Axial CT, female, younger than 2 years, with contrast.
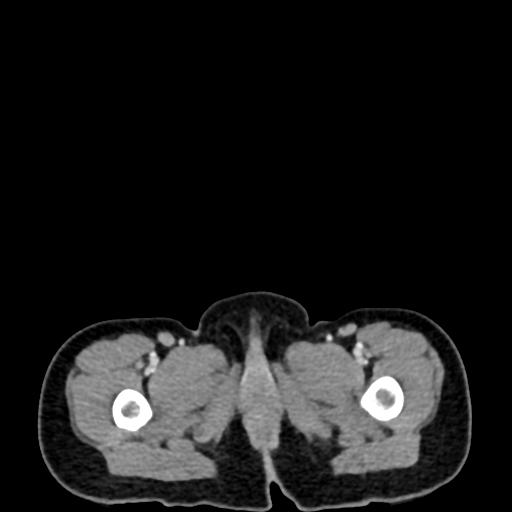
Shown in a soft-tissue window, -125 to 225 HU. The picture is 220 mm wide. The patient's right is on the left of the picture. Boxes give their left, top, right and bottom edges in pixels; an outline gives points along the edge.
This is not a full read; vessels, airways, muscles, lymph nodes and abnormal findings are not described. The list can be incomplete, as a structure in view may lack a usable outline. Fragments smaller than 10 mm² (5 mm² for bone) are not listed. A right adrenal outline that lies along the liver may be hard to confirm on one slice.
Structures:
- Right proximal femur: outline (124, 389) (131, 389) (140, 393) (146, 400) (151, 410) (151, 417) (135, 430) (123, 429) (119, 427) (114, 421) (112, 405) (116, 397)
- Left proximal femur: outline (386, 375) (392, 377) (401, 388) (403, 404) (401, 410) (395, 417) (382, 420) (370, 414) (362, 406) (360, 400) (374, 381)
- Outer skin contour: outline (242, 292) (271, 292) (290, 298) (306, 311) (313, 323) (374, 306) (403, 308) (432, 320) (455, 345) (469, 386) (471, 439) (461, 468) (442, 487) (414, 501) (394, 505) (376, 502) (362, 507) (322, 511) (298, 510) (275, 484) (270, 488) (271, 507) (265, 511) (233, 511) (205, 504) (169, 507) (156, 501) (108, 507) (87, 501) (65, 489) (48, 469) (38, 441) (40, 390) (58, 349) (79, 330) (116, 318) (157, 316) (176, 320) (192, 329) (215, 302)